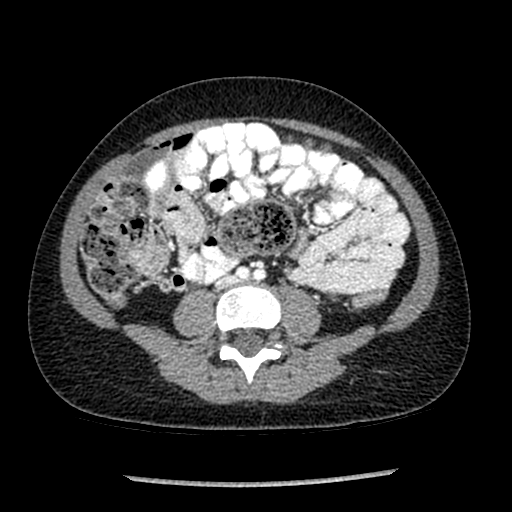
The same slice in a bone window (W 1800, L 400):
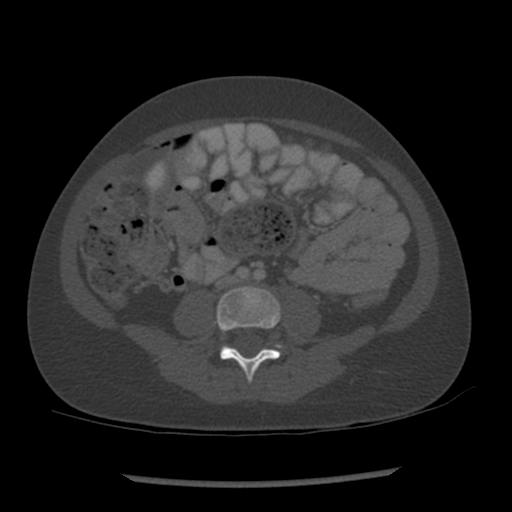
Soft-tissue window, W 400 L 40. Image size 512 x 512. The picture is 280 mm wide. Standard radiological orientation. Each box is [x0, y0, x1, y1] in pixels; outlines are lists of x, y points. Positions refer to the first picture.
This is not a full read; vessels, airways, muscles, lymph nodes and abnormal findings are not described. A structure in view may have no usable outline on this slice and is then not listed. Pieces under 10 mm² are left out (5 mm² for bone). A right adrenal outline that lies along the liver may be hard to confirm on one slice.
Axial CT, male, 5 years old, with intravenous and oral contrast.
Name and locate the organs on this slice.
- Large intestine: outline 109,181 116,187 113,210 123,242 124,256 139,272 138,280 126,291 125,301 121,306 106,303 91,288 79,247 80,231 88,212 98,192; outline 257,199 273,200 291,212 295,220 293,238 288,246 278,253 250,257 231,255 218,241 216,234 218,220 229,208; outline 301,229 307,232 309,236 309,242 301,254 297,258 292,259 288,256 287,252 297,238 299,231; [302, 136, 312, 147]; [320, 143, 329, 151]; [349, 291, 387, 308]; 27.3 cm²
- Small intestine: outline 239,121 265,124 287,145 298,145 322,154 337,154 357,166 366,177 375,177 382,182 409,224 409,234 403,245 403,262 389,288 363,290 335,301 309,285 292,282 286,276 286,270 299,265 300,257 316,236 330,227 312,221 313,204 326,193 316,187 302,193 296,200 284,194 280,184 270,184 263,197 230,205 219,215 205,201 203,187 196,204 210,226 217,246 236,260 232,269 208,285 190,283 179,291 165,288 159,277 146,276 133,263 119,220 117,170 164,140; 93.4 cm²
- Bones: [214, 285, 280, 330]; outline 224,346 235,348 246,358 253,357 263,348 275,349 280,353 280,355 275,359 269,358 262,361 253,373 252,379 249,382 243,369 234,359 222,359 220,357 220,351
- Skin surface: outline 231,76 292,78 317,84 347,98 394,137 439,200 453,230 465,272 470,312 469,342 454,380 436,400 420,411 389,421 359,423 338,429 229,431 166,428 84,413 59,397 42,375 30,344 28,293 42,231 65,186 98,142 146,101 184,84